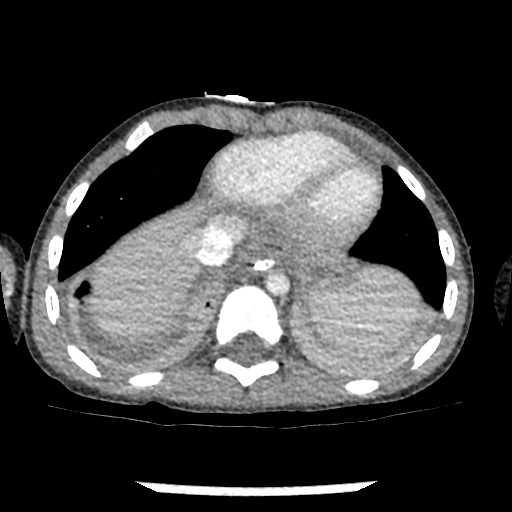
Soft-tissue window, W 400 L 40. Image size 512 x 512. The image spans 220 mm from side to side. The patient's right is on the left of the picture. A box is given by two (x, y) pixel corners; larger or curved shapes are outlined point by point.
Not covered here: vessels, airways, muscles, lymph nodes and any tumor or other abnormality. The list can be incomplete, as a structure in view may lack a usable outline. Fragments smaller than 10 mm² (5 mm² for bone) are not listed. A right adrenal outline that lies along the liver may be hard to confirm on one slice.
Pediatric CT, axial slice, 6 y, boy, with intravenous contrast.
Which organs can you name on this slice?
Vertebral canal, right lung, left lung, heart, esophagus, liver, spleen and stomach.
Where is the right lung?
Outline (188, 125) (224, 130) (230, 134) (230, 139) (206, 161) (191, 193) (185, 199) (142, 218) (88, 263) (60, 278) (60, 260) (68, 226) (98, 177) (113, 164) (127, 158) (151, 136) (166, 128); (78, 284)-(87, 295).
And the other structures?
- Vertebral canal: (230, 333)-(264, 363)
- Left lung: outline (385, 168) (391, 169) (425, 207) (435, 227) (445, 269) (445, 288) (439, 306) (429, 302) (417, 283) (399, 267) (353, 253) (357, 242) (382, 209)
- Heart: outline (292, 130) (338, 132) (360, 141) (374, 155) (380, 173) (379, 203) (368, 226) (353, 241) (323, 251) (298, 249) (217, 205) (205, 193) (202, 181) (206, 168) (225, 146) (244, 138)
- Esophagus: (247, 247)-(288, 272)
- Liver: outline (197, 199) (245, 220) (248, 229) (243, 231) (220, 213) (208, 216) (198, 240) (200, 269) (180, 310) (159, 333) (144, 340) (126, 341) (99, 331) (90, 316) (96, 266) (134, 232); (294, 251)-(357, 266)
- Spleen: outline (372, 265) (391, 268) (412, 283) (419, 298) (418, 314) (411, 331) (393, 350) (380, 356) (357, 357) (334, 349) (320, 337) (310, 319) (309, 293) (319, 280) (338, 287) (353, 284) (359, 279) (361, 269)
- Stomach: (327, 266)-(358, 285)
- Bone: (45, 286)-(59, 323); (48, 235)-(62, 269); (65, 182)-(88, 215); (68, 345)-(100, 376); (126, 122)-(152, 149); (129, 372)-(162, 387); outline (220, 358) (227, 359) (245, 368) (249, 368) (253, 365) (268, 361) (275, 362) (278, 367) (272, 373) (261, 375) (249, 385) (243, 385) (234, 375) (216, 368) (215, 364) (217, 360); outline (244, 286) (253, 286) (271, 299) (281, 330) (275, 342) (270, 343) (250, 329) (239, 332) (225, 343) (219, 342) (216, 331) (223, 303) (234, 290); (345, 379)-(378, 394); (398, 166)-(424, 199); (412, 335)-(440, 369); (439, 230)-(454, 265); (443, 281)-(458, 318)
- Body surface (skin): outline (194, 96) (256, 106) (304, 100) (344, 108) (382, 128) (423, 169) (449, 205) (461, 229) (475, 278) (475, 304) (467, 333) (459, 352) (440, 377) (417, 393) (389, 403) (310, 413) (284, 410) (252, 415) (207, 415) (155, 404) (120, 405) (91, 399) (59, 383) (36, 362) (1, 308) (4, 304) (0, 276) (1, 238) (22, 241) (32, 236) (68, 175) (117, 126) (158, 104); (502, 268)-(511, 291)